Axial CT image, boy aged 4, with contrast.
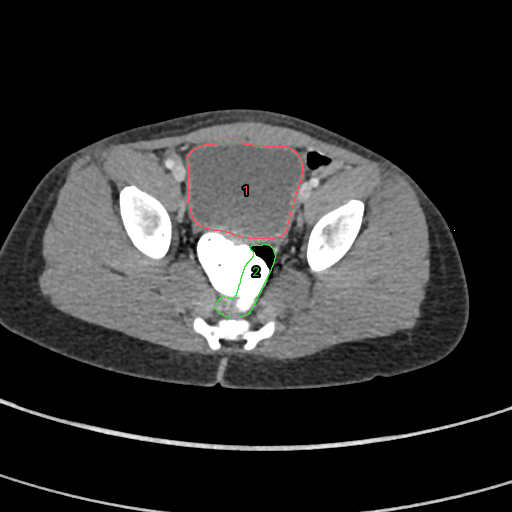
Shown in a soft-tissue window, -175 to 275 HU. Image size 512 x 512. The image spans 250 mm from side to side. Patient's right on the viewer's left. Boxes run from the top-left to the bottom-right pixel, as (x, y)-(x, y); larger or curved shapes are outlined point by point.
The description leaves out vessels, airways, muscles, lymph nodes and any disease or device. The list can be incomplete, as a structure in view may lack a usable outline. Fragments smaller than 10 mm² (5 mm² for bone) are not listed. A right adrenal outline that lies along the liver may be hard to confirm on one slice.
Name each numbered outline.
1: urinary bladder
2: rectum
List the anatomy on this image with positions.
Large intestine: (197, 232)-(252, 294); (304, 148)-(334, 172)
Urinary bladder: outline (216, 143) (286, 146) (298, 154) (303, 168) (301, 179) (287, 228) (281, 236) (241, 237) (204, 228) (195, 222) (188, 202) (186, 158) (198, 146)
Rectum: outline (262, 244) (268, 244) (273, 248) (275, 258) (252, 309) (248, 314) (239, 317) (228, 317) (219, 313) (215, 309) (217, 300) (222, 296) (232, 298) (236, 294) (244, 266) (253, 255) (249, 247) (251, 245)
Bones: outline (132, 185) (156, 199) (163, 206) (169, 217) (171, 224) (170, 242) (167, 251) (160, 258) (152, 258) (139, 250) (124, 226) (120, 212) (120, 193) (125, 187); outline (196, 318) (201, 318) (206, 324) (211, 327) (216, 327) (222, 320) (244, 320) (248, 324) (247, 330) (249, 332) (256, 332) (267, 323) (273, 322) (274, 330) (270, 336) (260, 339) (251, 349) (246, 349) (244, 347) (247, 343) (247, 340) (240, 333) (232, 339) (220, 337) (218, 339) (219, 347) (213, 349) (210, 347) (207, 339) (201, 333) (195, 330) (194, 321); outline (353, 199) (359, 200) (363, 204) (363, 213) (359, 229) (351, 245) (330, 266) (320, 271) (313, 270) (307, 259) (307, 246) (314, 226) (323, 216)
Skin surface: outline (235, 108) (279, 112) (327, 128) (385, 157) (424, 191) (453, 236) (468, 290) (465, 329) (449, 353) (421, 369) (356, 385) (317, 391) (245, 393) (217, 388) (165, 386) (103, 373) (58, 357) (1, 328) (1, 238) (35, 187) (57, 163) (88, 144) (130, 128) (187, 114)